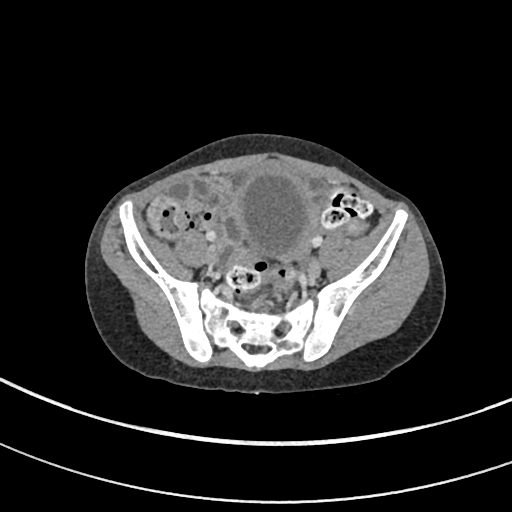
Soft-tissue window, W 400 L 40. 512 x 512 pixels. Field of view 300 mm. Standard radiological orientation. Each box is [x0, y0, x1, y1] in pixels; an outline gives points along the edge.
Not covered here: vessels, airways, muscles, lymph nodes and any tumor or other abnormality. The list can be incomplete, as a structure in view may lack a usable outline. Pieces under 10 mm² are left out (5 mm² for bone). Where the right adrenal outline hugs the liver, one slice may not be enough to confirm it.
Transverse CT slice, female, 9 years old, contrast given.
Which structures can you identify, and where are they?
Large intestine: [146, 193, 216, 240]; [225, 246, 296, 296]; [320, 184, 374, 235]
Small intestine: outline 252,166 254,167 253,170 237,185 232,197 232,212 244,239 241,242 221,244 216,242 217,234 210,226 218,219 218,209 215,205 205,203 193,195 178,199 164,190 173,182 187,176 234,173; outline 300,172 312,174 326,180 329,183 326,189 325,197 319,208 317,207 315,197 310,185 299,174
Urinary bladder: outline 261,168 279,168 292,173 306,185 313,199 317,226 305,247 292,257 276,257 258,249 245,235 236,215 234,197 238,188
Bones: outline 128,201 143,242 171,277 195,283 199,300 202,291 207,289 217,299 241,311 279,317 270,331 272,343 281,341 292,328 285,316 310,300 313,311 301,339 304,344 314,330 318,294 327,285 352,272 373,251 397,210 403,210 407,217 388,262 352,302 328,350 307,361 302,345 259,367 246,365 227,345 215,342 207,332 204,323 207,315 199,302 202,327 211,354 203,362 189,353 169,300 128,249 119,213 120,206 with a hole 231,319 237,320 246,330 237,342 226,325 with a hole 252,337 256,338 256,343 269,344 272,350 267,354 249,355 240,345
Skin surface: outline 250,133 293,136 338,152 407,198 425,221 443,267 443,312 429,340 410,359 381,379 355,387 303,393 202,391 153,379 131,369 110,351 100,336 88,306 84,265 90,235 105,206 132,182 189,152 228,136